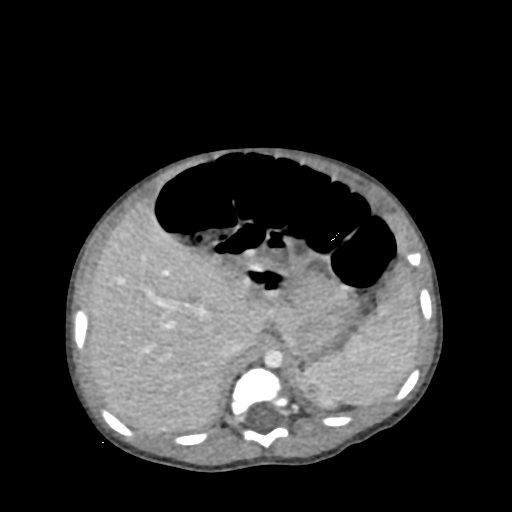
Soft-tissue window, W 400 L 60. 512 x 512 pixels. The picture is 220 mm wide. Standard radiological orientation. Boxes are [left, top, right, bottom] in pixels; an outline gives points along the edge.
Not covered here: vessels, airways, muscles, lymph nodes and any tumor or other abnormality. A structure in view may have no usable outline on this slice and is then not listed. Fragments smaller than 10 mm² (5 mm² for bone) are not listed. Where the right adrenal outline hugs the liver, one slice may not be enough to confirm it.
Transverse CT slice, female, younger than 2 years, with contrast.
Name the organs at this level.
Liver, large intestine, small intestine, stomach, spinal canal, pancreas, left adrenal gland, spleen and left kidney.
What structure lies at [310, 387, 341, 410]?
Left kidney.
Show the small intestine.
Outline 243,221 289,238 309,252 320,267 317,269 276,256 255,256 244,260 236,267 235,278 231,281 207,261 203,255 233,232.
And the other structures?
Liver: outline 148,194 152,194 150,212 153,223 167,239 207,262 236,287 263,302 268,310 260,338 225,370 209,425 200,431 181,435 147,434 123,422 102,397 90,364 90,299 98,262 122,218
Large intestine: outline 237,150 254,150 305,162 362,193 386,218 397,237 402,263 358,327 358,305 349,288 332,276 312,253 282,233 242,220 230,233 200,254 161,230 153,214 153,199 161,184 188,166
Stomach: outline 261,257 311,268 337,283 357,309 354,328 327,352 306,358 299,345 300,316 297,311 290,306 269,303 236,278 240,265
Spinal canal: [246, 404, 277, 432]
Pancreas: [274, 307, 299, 355]
Left adrenal gland: [295, 366, 308, 396]
Spleen: outline 405,269 416,291 420,316 419,342 409,373 391,396 378,403 354,405 327,394 308,379 305,368 349,339 394,278
Bones: [75, 311, 87, 347]; [103, 411, 131, 435]; [176, 434, 205, 444]; [232, 368, 279, 414]; [244, 428, 287, 446]; [324, 417, 350, 426]; [397, 370, 418, 399]; [407, 253, 420, 265]; [420, 290, 431, 318]
Skin surface: outline 250,147 285,148 342,162 374,178 403,205 427,245 437,276 443,316 439,358 427,388 396,423 325,459 301,465 269,464 229,471 192,471 149,461 109,441 94,426 78,400 68,372 64,347 64,314 72,269 98,219 137,182 199,154